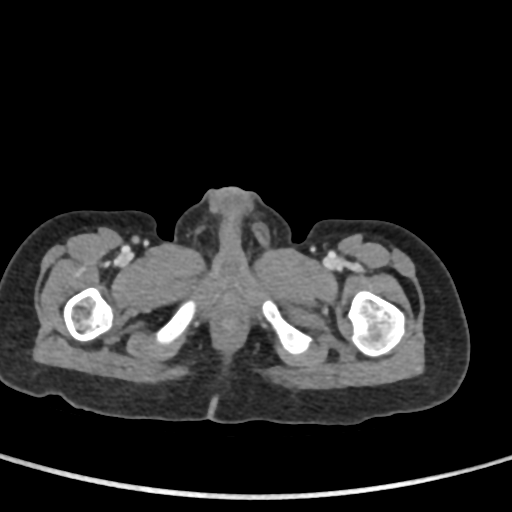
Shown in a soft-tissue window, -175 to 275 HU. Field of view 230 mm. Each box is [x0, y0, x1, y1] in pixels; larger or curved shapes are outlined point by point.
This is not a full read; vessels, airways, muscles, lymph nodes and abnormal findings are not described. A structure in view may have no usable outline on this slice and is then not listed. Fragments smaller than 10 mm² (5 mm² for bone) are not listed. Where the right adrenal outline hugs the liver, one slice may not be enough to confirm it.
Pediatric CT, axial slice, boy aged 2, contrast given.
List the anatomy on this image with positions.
Right proximal femur at outline 88,287 95,288 110,306 112,310 112,325 107,330 90,339 79,340 69,331 64,312 68,300; about 3.9 cm² on this slice. The left proximal femur is at outline 360,291 370,292 398,308 404,315 404,329 400,339 389,350 379,355 365,353 352,338 353,325 348,313 354,296; about 5.4 cm² on this slice. Other bones: outline 188,303 190,303 193,306 193,313 186,326 176,337 170,341 161,341 158,336 159,332 176,313 185,304; outline 266,303 271,303 276,308 280,316 289,325 304,334 308,338 309,342 304,350 299,353 293,353 283,345 276,329 264,313 264,305. Outer skin contour: outline 227,187 256,195 299,232 333,219 380,220 404,228 422,240 448,271 467,323 469,360 457,389 441,403 420,411 352,425 286,425 125,419 85,411 58,399 29,395 1,385 1,268 35,229 58,215 82,210 134,211 148,216 162,227 169,227 204,195.